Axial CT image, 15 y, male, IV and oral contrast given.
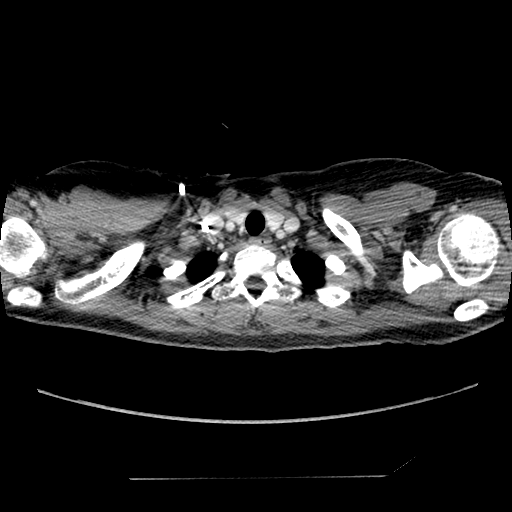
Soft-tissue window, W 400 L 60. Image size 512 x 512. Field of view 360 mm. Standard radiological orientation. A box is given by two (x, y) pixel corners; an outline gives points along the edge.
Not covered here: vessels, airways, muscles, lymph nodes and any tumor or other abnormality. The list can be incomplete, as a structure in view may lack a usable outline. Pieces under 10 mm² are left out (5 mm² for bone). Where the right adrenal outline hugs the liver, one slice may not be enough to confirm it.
Outlined structures:
The right lung is at outline (207, 252) (215, 257) (215, 265) (208, 275) (202, 279) (193, 281) (188, 275) (188, 267) (195, 258). Esophagus: outline (265, 236) (271, 237) (272, 241) (264, 244) (252, 243) (245, 246) (242, 246) (240, 244) (241, 239). The spinal canal is at outline (253, 276) (259, 277) (264, 282) (265, 285) (264, 289) (258, 294) (250, 292) (246, 287) (247, 279). The left lung is at outline (299, 252) (308, 252) (310, 254) (313, 254) (323, 263) (323, 280) (319, 286) (313, 289) (307, 287) (302, 282) (302, 280) (292, 266) (292, 259). Bones at outline (12, 217) (20, 218) (26, 222) (44, 245) (43, 256) (38, 257) (33, 262) (29, 271) (24, 276) (18, 276) (1, 266) (0, 245) (2, 226); outline (24, 288) (30, 288) (39, 295) (39, 302) (36, 305) (29, 305) (26, 303) (15, 304) (8, 299) (10, 291) (13, 289) (21, 290); outline (131, 244) (140, 244) (141, 254) (131, 271) (116, 286) (77, 305) (64, 303) (57, 298) (58, 293) (56, 288) (60, 280) (69, 282) (96, 272) (117, 251); outline (176, 260) (182, 261) (185, 264) (185, 268) (175, 278) (167, 279) (164, 275) (164, 271) (171, 266); outline (217, 272) (222, 272) (223, 276) (214, 285) (210, 286) (203, 292) (200, 300) (193, 303) (190, 307) (174, 308) (172, 306) (169, 301) (169, 298) (172, 295) (202, 282); outline (249, 246) (258, 246) (271, 252) (275, 256) (272, 269) (283, 260) (289, 262) (299, 280) (297, 288) (300, 292) (296, 297) (281, 300) (267, 299) (258, 305) (253, 305) (241, 293) (226, 301) (212, 294) (217, 286) (223, 286) (231, 282) (235, 275) (234, 261) (236, 255) with a hole (254, 275) (260, 275) (266, 282) (266, 287) (259, 297) (251, 294) (250, 289) (247, 289) (243, 284) (246, 279) (250, 279); outline (328, 285) (340, 286) (348, 293) (348, 297) (342, 303) (334, 307) (325, 305) (320, 301) (318, 291); outline (326, 209) (329, 209) (349, 222) (355, 229) (359, 235) (361, 245) (361, 250) (358, 253) (350, 250) (349, 247) (327, 225) (324, 220) (324, 211); outline (330, 255) (336, 256) (343, 263) (345, 268) (341, 274) (335, 273) (327, 266) (326, 259); outline (406, 252) (410, 252) (427, 266) (432, 264) (436, 265) (440, 269) (441, 275) (432, 281) (429, 281) (418, 286) (411, 292) (406, 291) (403, 285) (404, 268) (402, 259); outline (464, 214) (474, 215) (488, 224) (498, 244) (495, 268) (473, 285) (460, 285) (451, 276) (438, 254) (438, 240) (442, 236) (444, 228) (449, 222); outline (472, 300) (481, 300) (487, 306) (486, 309) (479, 315) (470, 319) (457, 319) (454, 316) (456, 309) (462, 304). Skin surface at outline (362, 158) (415, 160) (448, 172) (480, 174) (498, 183) (510, 215) (511, 282) (505, 310) (494, 326) (458, 341) (435, 345) (382, 343) (287, 351) (224, 351) (147, 343) (32, 323) (14, 317) (1, 296) (1, 215) (12, 181) (19, 174) (42, 174) (73, 162) (103, 160) (183, 175) (262, 176) (313, 170).